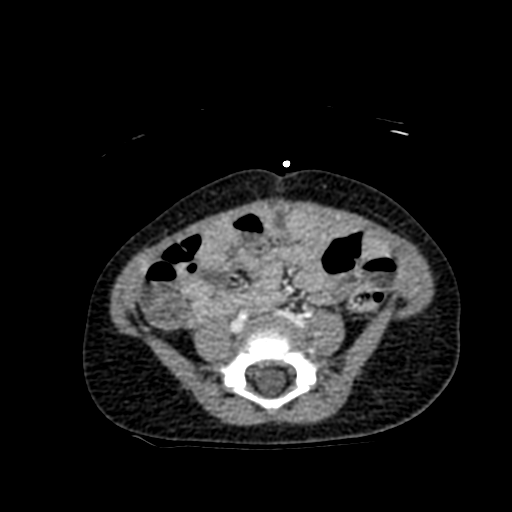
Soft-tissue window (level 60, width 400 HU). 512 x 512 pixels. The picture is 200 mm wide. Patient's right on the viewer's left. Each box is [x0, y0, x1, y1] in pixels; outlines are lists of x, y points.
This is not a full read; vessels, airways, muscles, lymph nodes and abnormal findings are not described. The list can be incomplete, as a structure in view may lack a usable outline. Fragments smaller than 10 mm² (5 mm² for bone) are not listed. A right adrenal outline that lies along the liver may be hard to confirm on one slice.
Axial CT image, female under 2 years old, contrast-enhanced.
Structures:
Large intestine: outline 192,232 202,232 206,239 198,256 184,263 178,272 178,286 189,303 187,319 175,329 156,328 146,321 138,310 137,293 140,280 148,265 161,251 177,239; outline 360,227 365,231 363,256 389,254 398,262 400,274 397,286 383,303 375,310 363,313 353,311 348,302 350,295 360,283 360,273 355,271 345,276 331,277 319,268 320,255 328,240 337,234
Small intestine: outline 268,204 288,205 354,222 355,226 338,231 323,242 316,257 316,268 325,278 333,280 356,276 355,284 339,303 315,305 293,283 298,264 286,263 279,281 284,298 277,307 266,312 240,309 207,325 189,328 187,324 192,305 180,284 181,268 202,254 207,244 206,230 212,224; [366, 234, 389, 255]
Bones: outline 268,332 276,333 285,338 289,346 289,352 299,352 315,367 315,381 309,388 276,408 266,408 234,391 232,387 225,384 225,375 221,370 227,367 241,352 246,353 248,351 246,348 252,335 256,336 with a hole 271,358 282,359 296,369 297,387 283,397 268,400 259,398 244,389 244,371 251,363
Skin surface: outline 247,168 275,172 315,168 369,184 403,206 442,249 459,286 460,356 447,387 418,416 392,429 328,447 229,450 184,447 155,438 138,439 98,410 84,381 81,350 88,302 101,270 130,236 175,201 212,180